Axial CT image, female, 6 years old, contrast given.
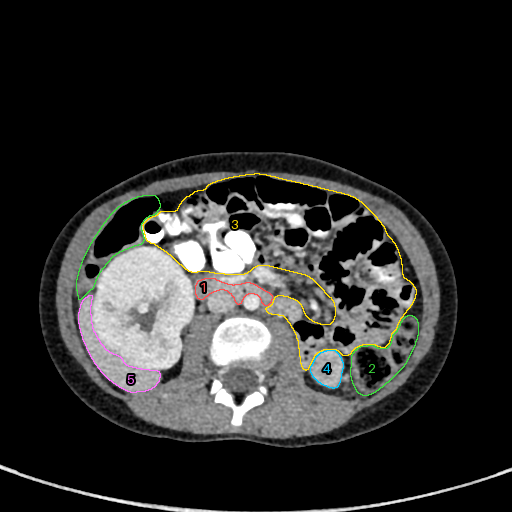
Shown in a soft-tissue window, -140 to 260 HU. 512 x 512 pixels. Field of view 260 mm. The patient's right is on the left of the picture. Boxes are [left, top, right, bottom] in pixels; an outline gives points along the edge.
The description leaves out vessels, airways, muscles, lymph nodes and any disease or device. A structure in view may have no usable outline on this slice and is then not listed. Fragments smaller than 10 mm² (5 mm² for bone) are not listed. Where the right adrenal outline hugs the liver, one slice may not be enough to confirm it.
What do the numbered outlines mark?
1: duodenum
2: large intestine
3: small intestine
4: left kidney
5: liver
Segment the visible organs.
| Organ or tissue | Where |
|---|---|
| Liver | outline 88,295 92,295 90,306 92,327 100,342 107,350 120,356 129,366 159,371 159,381 154,387 145,391 127,391 109,380 94,363 82,339 78,323 80,304 |
| Duodenum | outline 204,278 215,278 222,282 233,285 250,282 269,292 272,295 272,299 268,305 264,305 256,294 249,293 243,298 241,303 237,304 231,294 223,289 214,291 203,299 199,299 195,294 195,285 198,280 |
| Small intestine | outline 254,173 348,194 361,201 381,222 398,249 403,276 416,289 412,304 385,347 363,344 348,355 342,355 335,349 324,349 314,356 305,370 300,363 298,341 290,324 282,315 268,313 265,308 275,296 288,296 301,304 310,319 329,324 335,315 334,303 311,278 268,265 258,265 244,274 191,272 146,240 142,225 148,218 160,211 176,210 186,196 212,182 |
| Large intestine | outline 142,195 155,195 160,203 157,212 147,217 141,224 143,242 114,255 99,273 93,288 81,299 78,299 76,279 82,259 93,238 118,206; outline 407,315 412,315 417,319 418,335 406,363 375,392 368,395 358,393 350,376 352,353 360,346 373,345 378,348 386,348 390,344 392,335 397,330 400,322 |
| Right kidney | outline 141,246 157,248 169,256 189,278 193,291 193,316 179,332 181,353 174,364 164,369 127,363 121,355 104,345 93,326 92,302 102,272 121,253 |
| Left kidney | [310, 350, 343, 388] |
| Skeleton | [211, 317, 270, 365]; outline 215,380 218,380 220,382 222,388 231,396 234,405 237,407 244,402 247,396 255,391 258,392 260,390 260,387 263,387 265,389 265,393 262,394 263,401 259,405 256,405 245,412 242,416 241,423 239,425 234,425 231,422 233,417 233,409 214,400 216,395 211,392 211,389 |
| Outer skin contour | outline 215,152 286,152 335,164 393,191 417,209 435,230 455,277 455,330 437,377 423,396 402,415 349,439 303,447 280,447 241,440 178,441 136,433 113,423 85,404 63,380 46,347 39,313 42,271 59,233 84,205 122,181 171,160 |